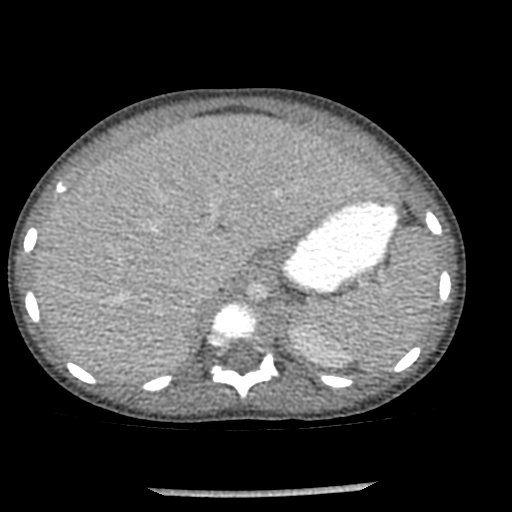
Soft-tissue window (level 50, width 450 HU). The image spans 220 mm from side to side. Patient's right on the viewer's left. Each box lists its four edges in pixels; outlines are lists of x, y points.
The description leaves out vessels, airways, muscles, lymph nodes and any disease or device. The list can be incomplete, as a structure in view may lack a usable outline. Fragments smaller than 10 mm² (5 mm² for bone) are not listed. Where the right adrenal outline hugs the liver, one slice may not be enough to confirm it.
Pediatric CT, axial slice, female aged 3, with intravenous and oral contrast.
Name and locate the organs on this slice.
Liver: outline (228, 113) (268, 116) (313, 132) (370, 171) (401, 199) (401, 203) (371, 195) (346, 199) (325, 210) (281, 243) (255, 251) (223, 286) (204, 301) (191, 347) (177, 370) (145, 381) (122, 381) (85, 368) (60, 346) (42, 312) (37, 248) (48, 217) (67, 190) (103, 161) (173, 124). The spinal canal is at left=224, top=340, right=257, bottom=371. Stomach at outline (359, 198) (394, 203) (399, 213) (385, 254) (371, 272) (337, 291) (316, 293) (291, 284) (277, 269) (259, 260) (261, 252) (292, 239) (332, 208). The spleen is at outline (408, 227) (427, 233) (435, 250) (439, 272) (434, 305) (418, 336) (395, 360) (377, 370) (366, 370) (349, 347) (326, 325) (318, 321) (293, 323) (287, 318) (286, 310) (295, 300) (331, 298) (354, 291) (364, 284) (379, 284) (397, 234). Left kidney at left=288, top=324, right=353, bottom=368. Bones at left=24, top=228, right=37, bottom=252; left=25, top=292, right=39, bottom=321; left=58, top=184, right=63, bottom=191; left=67, top=362, right=95, bottom=383; left=143, top=376, right=171, bottom=390; left=212, top=304, right=255, bottom=338; outline (268, 354) (271, 354) (273, 359) (273, 366) (277, 374) (272, 375) (268, 380) (256, 382) (250, 386) (243, 397) (231, 384) (215, 382) (213, 380) (214, 375) (212, 373) (212, 369) (214, 366) (219, 366) (223, 370) (232, 370) (240, 376) (243, 376) (251, 371) (258, 370) (263, 359); left=321, top=375, right=351, bottom=387; left=394, top=347, right=419, bottom=371; left=426, top=212, right=441, bottom=234; left=439, top=272, right=450, bottom=300. Skin surface: outline (202, 88) (283, 88) (308, 92) (345, 105) (374, 122) (402, 145) (445, 197) (457, 221) (465, 253) (465, 295) (461, 314) (455, 332) (437, 363) (418, 382) (391, 401) (358, 415) (319, 421) (168, 423) (135, 419) (102, 409) (68, 391) (45, 371) (26, 345) (12, 310) (6, 269) (16, 222) (40, 178) (75, 140) (114, 112) (153, 96).